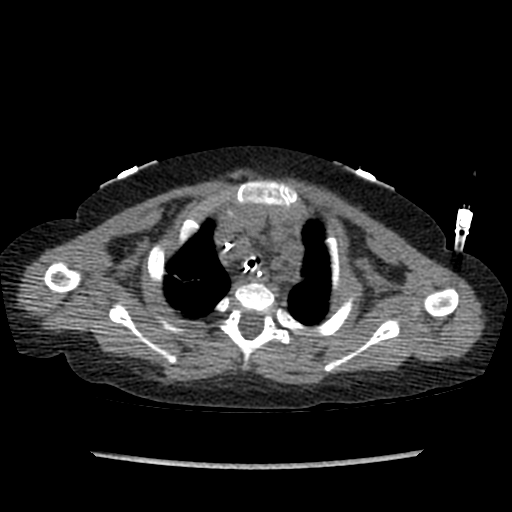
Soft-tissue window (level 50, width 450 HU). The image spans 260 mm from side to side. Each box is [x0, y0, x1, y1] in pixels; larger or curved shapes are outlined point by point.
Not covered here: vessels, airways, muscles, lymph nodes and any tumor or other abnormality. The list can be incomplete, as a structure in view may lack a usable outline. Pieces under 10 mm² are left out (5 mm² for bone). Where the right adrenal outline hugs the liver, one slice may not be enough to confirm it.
Pediatric CT, axial slice, female aged 2.
On this slice:
Spinal canal: [239, 311, 262, 338]. The right lung is at outline 208,220 213,223 211,236 213,248 229,278 229,288 209,312 200,316 191,316 174,307 166,297 164,290 164,279 168,275 166,267. The left lung is at outline 310,218 319,218 325,227 324,242 330,261 331,291 329,308 325,317 316,324 305,325 291,315 288,310 287,298 289,291 301,278 300,268 304,252 301,230. The esophagus is at [248, 265, 270, 282]. Skeleton at [44, 263, 79, 292]; outline 117,305 120,305 127,312 134,327 143,338 170,356 173,356 175,358 175,361 171,362 162,353 143,341 126,325 113,321 110,318 109,313; [148, 247, 163, 279]; [164, 322, 179, 331]; [180, 219, 197, 239]; [218, 298, 228, 310]; outline 234,310 239,311 237,328 241,336 245,340 255,339 263,331 265,318 269,316 273,322 273,326 275,329 284,330 287,332 289,338 288,342 285,343 279,339 272,338 264,342 260,346 254,348 246,358 246,355 243,350 221,327 225,324 226,320 230,317; [236, 284, 273, 310]; [237, 183, 296, 204]; [277, 310, 301, 329]; outline 347,302 351,304 350,310 341,325 333,333 329,335 322,334 319,331 319,328; outline 389,320 397,323 399,330 397,335 391,338 382,339 376,343 372,343 366,348 358,351 350,358 334,366 331,369 325,369 325,367 330,363 335,362 337,360 341,360 344,357 356,352 370,340 374,333 382,324; [327, 238, 338, 283]; [425, 289, 458, 316]. The outer skin contour is at outline 236,145 288,148 363,170 417,205 455,242 482,262 494,274 506,297 499,332 482,370 463,383 406,397 363,403 331,403 298,411 257,411 143,399 88,381 61,359 33,356 20,348 1,300 1,248 39,224 68,216 100,186 129,168 200,150.